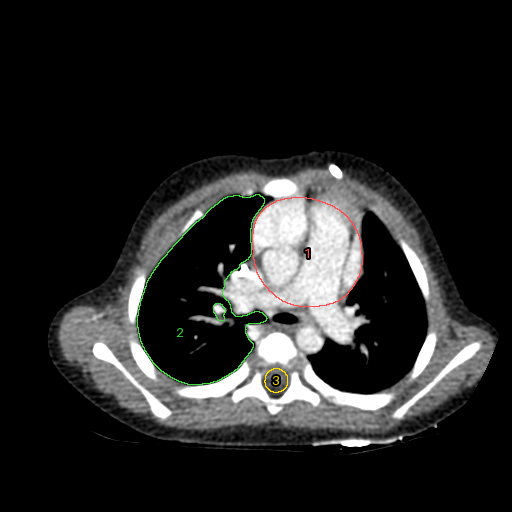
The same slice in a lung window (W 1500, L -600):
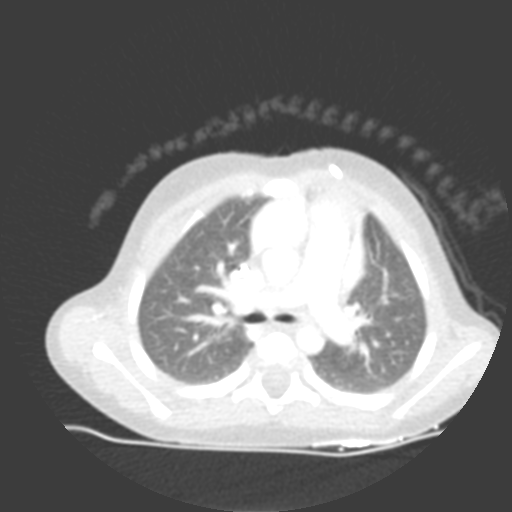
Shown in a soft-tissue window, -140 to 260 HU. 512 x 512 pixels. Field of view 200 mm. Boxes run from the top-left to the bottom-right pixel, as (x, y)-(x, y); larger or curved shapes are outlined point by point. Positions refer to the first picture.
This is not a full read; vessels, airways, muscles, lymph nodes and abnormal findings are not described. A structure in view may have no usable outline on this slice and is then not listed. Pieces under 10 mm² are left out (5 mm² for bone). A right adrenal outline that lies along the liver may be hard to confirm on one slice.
Axial CT, girl under 2 years old, with intravenous contrast.
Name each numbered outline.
1: heart
2: right lung
3: spinal canal
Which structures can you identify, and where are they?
- Right lung: outline (255, 194) (262, 196) (264, 203) (251, 223) (251, 254) (224, 281) (222, 294) (236, 316) (259, 311) (267, 318) (263, 322) (246, 325) (245, 332) (253, 347) (233, 372) (210, 383) (178, 381) (152, 362) (140, 341) (137, 315) (146, 282) (172, 246) (211, 207) (227, 196) (249, 197)
- Heart: outline (291, 197) (312, 198) (330, 204) (343, 212) (357, 230) (361, 242) (361, 270) (352, 288) (338, 301) (319, 306) (287, 303) (269, 291) (256, 272) (252, 249) (255, 220) (269, 204)
- Esophagus: (262, 322)-(291, 332)
- Spinal canal: (264, 368)-(287, 392)
- Left lung: outline (369, 216) (381, 224) (409, 266) (423, 302) (425, 333) (413, 363) (397, 380) (372, 391) (356, 391) (325, 380) (316, 372) (311, 358) (329, 341) (351, 353) (369, 355) (360, 331) (372, 319) (359, 302) (349, 301) (352, 291) (366, 274) (363, 229)
- Bones: outline (98, 342) (103, 343) (135, 381) (170, 412) (166, 417) (159, 417) (152, 411) (151, 406) (142, 391) (120, 369) (112, 363) (100, 359) (94, 355) (92, 350) (94, 345); (130, 280)-(143, 318); (131, 342)-(155, 378); outline (244, 364) (248, 368) (246, 376) (234, 388) (221, 396) (196, 398) (181, 395) (178, 392) (179, 390) (187, 387) (203, 386) (219, 382) (234, 374); (184, 212)-(201, 229); outline (294, 372) (297, 373) (297, 376) (303, 386) (317, 394) (319, 397) (319, 402) (316, 405) (304, 399) (294, 399) (286, 403) (277, 403) (276, 405) (280, 406) (281, 408) (275, 413) (271, 413) (268, 409) (268, 405) (257, 397) (246, 396) (236, 402) (232, 399) (232, 396) (236, 390) (250, 383) (254, 376) (259, 373) (261, 385) (268, 397) (271, 400) (278, 400) (290, 386) (291, 376); (257, 332)-(296, 364); (266, 180)-(295, 195); outline (308, 364) (314, 374) (319, 379) (331, 388) (340, 392) (359, 395) (387, 394) (391, 395) (391, 397) (386, 404) (373, 410) (362, 409) (352, 405) (337, 403) (333, 400) (332, 395) (325, 396) (305, 378) (304, 370); outline (476, 342) (479, 344) (479, 347) (469, 358) (446, 373) (429, 390) (409, 406) (400, 417) (394, 416) (395, 412) (399, 408) (432, 382) (457, 354) (466, 346); outline (406, 249) (413, 254) (422, 269) (423, 275) (426, 280) (427, 293) (425, 293) (422, 289) (420, 281) (411, 264) (406, 259); (412, 333)-(435, 377)
- Skin surface: outline (324, 149) (351, 152) (371, 160) (405, 186) (427, 217) (463, 299) (497, 330) (497, 340) (477, 384) (458, 410) (423, 436) (387, 448) (378, 448) (359, 438) (296, 451) (184, 448) (166, 445) (117, 421) (83, 397) (61, 376) (50, 359) (46, 343) (53, 316) (68, 300) (107, 276) (140, 208) (164, 178) (192, 161) (217, 154) (285, 157)